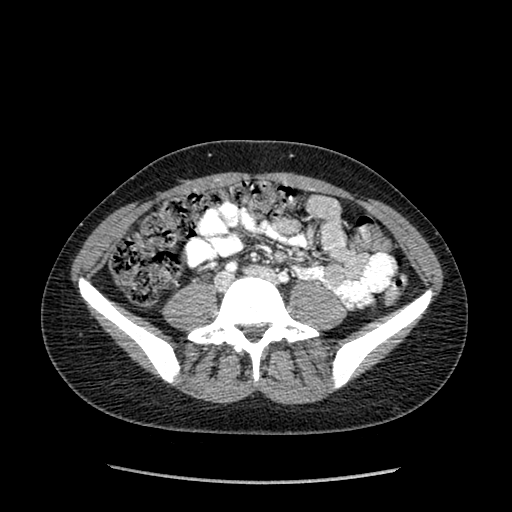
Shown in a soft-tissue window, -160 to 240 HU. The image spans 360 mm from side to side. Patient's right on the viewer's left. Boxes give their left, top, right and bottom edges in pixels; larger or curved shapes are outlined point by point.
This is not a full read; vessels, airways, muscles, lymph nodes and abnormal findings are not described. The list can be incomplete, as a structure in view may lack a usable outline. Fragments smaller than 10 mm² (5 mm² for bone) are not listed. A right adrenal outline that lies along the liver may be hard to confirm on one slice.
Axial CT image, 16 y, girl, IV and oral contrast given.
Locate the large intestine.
Outline (246, 180) (264, 180) (298, 188) (305, 197) (303, 206) (293, 214) (261, 220) (240, 203) (222, 201) (210, 205) (197, 223) (197, 234) (185, 244) (185, 266) (177, 289) (164, 291) (150, 309) (140, 307) (124, 296) (110, 275) (110, 255) (118, 242) (130, 230) (137, 228) (157, 204) (174, 196); left=343, top=213, right=397, bottom=252; left=384, top=272, right=407, bottom=306.
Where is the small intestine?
Outline (223, 203) (243, 207) (257, 221) (273, 223) (289, 218) (297, 220) (303, 226) (307, 246) (295, 247) (240, 227) (237, 232) (244, 243) (242, 249) (221, 256) (217, 255) (209, 261) (191, 267) (186, 252) (187, 244) (198, 238) (199, 224) (205, 213); left=274, top=250, right=285, bottom=263; outline (313, 194) (329, 196) (338, 201) (341, 224) (351, 247) (367, 254) (390, 256) (395, 262) (395, 271) (385, 288) (375, 292) (371, 301) (361, 307) (349, 309) (323, 282) (301, 279) (292, 268) (293, 265) (325, 265) (330, 261) (320, 243) (319, 229) (322, 221) (310, 215) (306, 208) (307, 200).
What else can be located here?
Bones: outline (81, 278) (100, 293) (122, 315) (170, 345) (179, 366) (179, 370) (172, 381) (165, 380) (157, 372) (145, 352) (131, 337) (88, 303) (80, 292) (79, 281); outline (245, 278) (269, 282) (278, 291) (290, 317) (318, 333) (316, 336) (295, 341) (285, 338) (272, 340) (262, 350) (257, 379) (254, 379) (252, 359) (246, 350) (237, 351) (224, 341) (197, 343) (188, 337) (193, 330) (209, 325) (216, 318) (229, 287) (235, 281) with a hole (265, 322) (270, 325) (262, 338) (255, 343) (250, 342) (236, 327) (239, 323) (245, 325); outline (428, 290) (431, 292) (431, 296) (424, 310) (405, 327) (377, 345) (363, 359) (348, 380) (336, 387) (333, 378) (333, 362) (338, 350) (345, 343) (384, 324) (390, 317) (393, 317)
Skin surface: outline (216, 140) (283, 140) (339, 152) (383, 177) (433, 225) (447, 245) (463, 282) (467, 299) (467, 334) (454, 370) (430, 399) (397, 419) (355, 431) (305, 436) (228, 435) (166, 431) (135, 425) (96, 409) (66, 384) (48, 356) (40, 325) (44, 288) (64, 244) (102, 200) (139, 170) (173, 151)